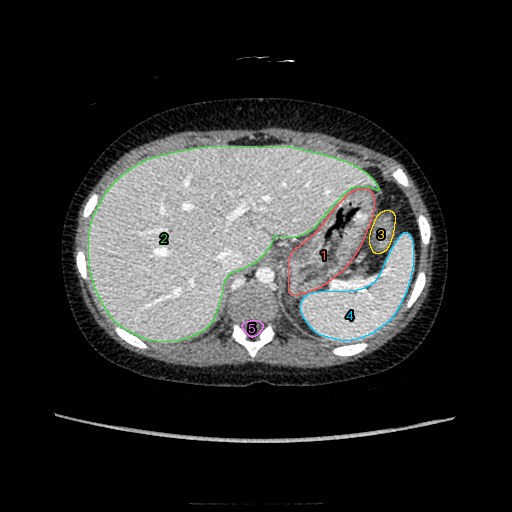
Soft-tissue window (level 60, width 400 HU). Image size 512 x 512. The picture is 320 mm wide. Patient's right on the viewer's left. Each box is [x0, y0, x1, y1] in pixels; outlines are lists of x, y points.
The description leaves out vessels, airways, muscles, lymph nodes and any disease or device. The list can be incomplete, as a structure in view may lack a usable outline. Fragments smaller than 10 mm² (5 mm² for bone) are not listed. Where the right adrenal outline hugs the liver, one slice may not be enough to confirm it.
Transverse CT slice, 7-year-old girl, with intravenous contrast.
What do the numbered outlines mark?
1: stomach
2: liver
3: large intestine
4: spleen
5: spinal canal
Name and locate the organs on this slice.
Spinal canal at outline 250,320 257,320 263,324 263,327 260,332 252,337 249,336 241,326 244,322. The liver is at outline 204,146 289,146 308,150 353,164 366,172 379,189 352,187 311,230 294,237 275,235 258,260 227,276 215,317 201,332 180,340 145,339 118,325 94,288 88,262 92,216 108,188 136,164 155,156. Spleen at outline 403,232 407,232 412,239 413,266 405,295 392,318 374,332 357,339 340,340 315,332 300,311 303,297 312,292 348,291 369,285 380,273 392,246. Stomach at outline 359,188 367,188 372,192 374,209 356,254 326,284 305,293 291,294 288,291 288,262 291,252 319,228 348,193. The large intestine is at outline 384,210 390,210 395,215 393,235 387,249 381,253 375,253 372,251 369,244 369,234 376,216. Skeleton at [76, 252, 86, 277]; [84, 195, 97, 217]; outline 118,327 137,337 145,345 145,347 141,348 127,342 116,331 116,328; outline 235,326 239,327 242,330 245,334 245,339 250,342 258,341 260,339 260,334 268,326 271,328 273,335 271,339 260,347 252,356 248,350 233,337 232,335; outline 358,343 364,343 366,345 361,351 355,354 341,356 334,353 334,350 336,348 344,345; [393, 169, 407, 185]; outline 421,273 423,273 425,277 424,286 411,305 408,306 407,303 412,294 417,277; [418, 216, 430, 243]. The outer skin contour is at outline 224,98 293,98 355,112 393,136 424,173 445,223 447,275 441,304 429,332 420,345 395,366 374,375 314,387 269,384 205,387 150,379 124,369 99,354 80,331 66,295 61,257 64,220 80,182 102,152 142,120 184,104.